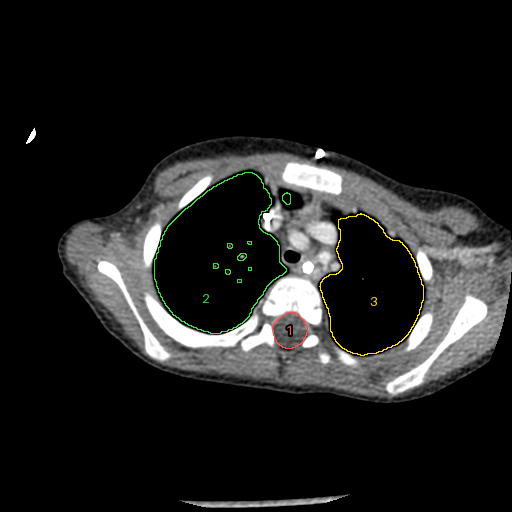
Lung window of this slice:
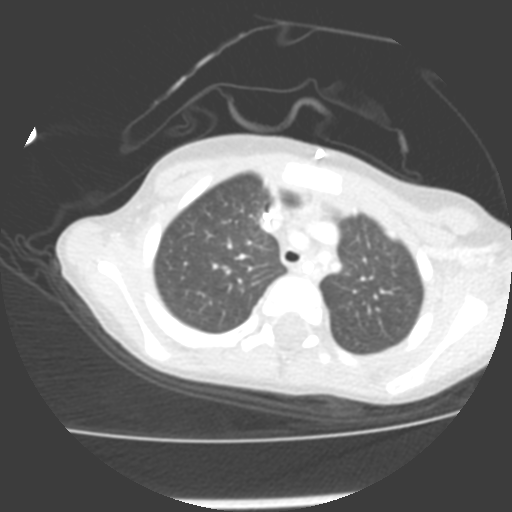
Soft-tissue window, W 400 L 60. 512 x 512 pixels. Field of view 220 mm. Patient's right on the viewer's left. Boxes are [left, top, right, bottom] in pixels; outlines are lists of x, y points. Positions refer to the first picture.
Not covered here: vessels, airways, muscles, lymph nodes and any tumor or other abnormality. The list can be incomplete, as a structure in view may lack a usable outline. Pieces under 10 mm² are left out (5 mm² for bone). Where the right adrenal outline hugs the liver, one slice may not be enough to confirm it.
Axial CT, male aged 2, with intravenous and oral contrast.
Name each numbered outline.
1: vertebral canal
2: right lung
3: left lung
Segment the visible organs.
- Right lung: outline 244,172 256,174 269,193 271,204 261,212 258,223 277,241 279,261 286,271 266,287 242,323 227,331 210,333 181,321 165,305 154,279 154,259 167,226 185,208 213,186; [282, 192, 290, 204]
- Vertebral canal: [272, 312, 307, 348]
- Thymus: [297, 195, 321, 215]
- Esophagus: [298, 258, 317, 278]
- Left lung: outline 360,213 377,222 388,237 402,242 415,262 423,285 419,314 408,334 391,347 364,355 347,351 335,341 319,286 324,277 342,268 336,251 340,239 338,219
- Bone: outline 101,261 107,261 116,267 120,273 126,291 141,320 162,348 169,355 166,358 160,359 154,357 146,351 145,337 140,322 118,284 109,276 102,273 98,269 98,264; [143, 224, 160, 266]; outline 146,295 153,298 172,318 184,327 208,336 219,336 231,332 254,316 257,317 257,322 250,332 240,338 233,345 189,346 176,340 160,327 147,306; outline 207,176 210,178 207,186 190,201 180,207 179,203 181,199 201,179; [242, 324, 273, 350]; [263, 278, 321, 324]; [282, 163, 341, 193]; [303, 335, 318, 347]; [320, 354, 328, 363]; [340, 352, 354, 364]; outline 467,296 478,299 485,305 485,316 458,339 450,343 436,357 424,373 421,382 396,394 389,393 387,386 390,382 422,364 435,351 447,335; [407, 314, 432, 349]; [417, 251, 432, 279]
- Body surface (skin): outline 226,136 282,138 338,152 398,180 461,196 510,228 510,305 487,359 470,374 432,394 384,403 191,379 154,367 126,348 103,326 67,278 60,260 62,238 77,223 107,214 125,204 155,166 172,152 196,142